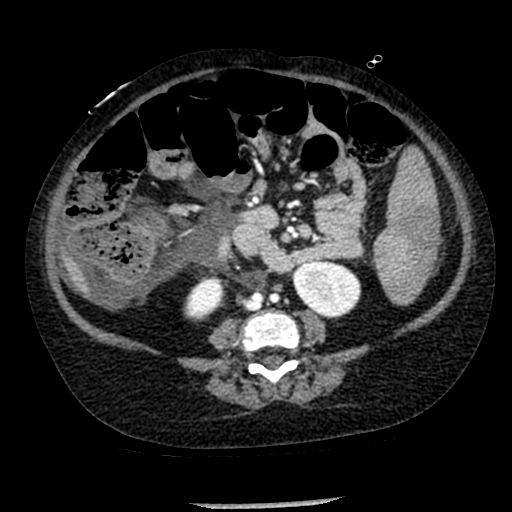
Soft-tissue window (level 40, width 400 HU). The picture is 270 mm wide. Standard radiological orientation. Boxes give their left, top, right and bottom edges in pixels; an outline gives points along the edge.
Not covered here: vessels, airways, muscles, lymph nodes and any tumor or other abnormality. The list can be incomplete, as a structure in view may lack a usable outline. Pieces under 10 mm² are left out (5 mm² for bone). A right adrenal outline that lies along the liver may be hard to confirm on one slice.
Axial CT image, boy, 2 years old, contrast-enhanced.
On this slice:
Liver at outline (61, 249) (63, 249) (66, 252) (81, 271) (90, 290) (89, 297) (80, 291) (70, 280) (61, 258); about 1.6 cm² on this slice. The spleen is at outline (408, 146) (415, 146) (421, 152) (431, 172) (441, 240) (433, 268) (420, 293) (408, 305) (397, 305) (382, 287) (373, 246) (376, 237) (387, 226) (388, 195) (400, 156); about 20.5 cm² on this slice. Small intestine at outline (237, 67) (328, 83) (344, 92) (344, 120) (348, 134) (343, 152) (361, 169) (366, 183) (364, 208) (358, 227) (364, 255) (307, 261) (283, 273) (270, 271) (259, 255) (250, 256) (236, 248) (227, 265) (219, 262) (216, 255) (218, 239) (232, 233) (238, 212) (264, 203) (272, 205) (281, 219) (280, 224) (269, 232) (282, 248) (293, 251) (327, 240) (316, 225) (311, 202) (338, 192) (349, 194) (352, 182) (337, 182) (331, 166) (317, 174) (299, 169) (296, 152) (303, 139) (301, 132) (277, 137) (264, 129) (272, 151) (272, 158) (267, 163) (260, 160) (248, 141) (240, 139) (241, 154) (250, 159) (253, 177) (250, 186) (238, 194) (181, 179) (154, 176) (149, 172) (148, 163) (151, 161) (177, 169) (191, 159) (179, 106) (190, 96) (193, 82); about 62.7 cm² on this slice. Large intestine at outline (178, 81) (190, 86) (189, 94) (177, 106) (181, 136) (189, 157) (177, 166) (157, 158) (151, 159) (118, 218) (119, 221) (127, 220) (140, 207) (154, 204) (166, 214) (175, 231) (167, 239) (159, 237) (155, 240) (148, 273) (137, 283) (123, 283) (101, 267) (68, 251) (66, 240) (69, 232) (62, 215) (65, 188) (77, 163) (106, 128) (126, 112) (136, 109) (149, 96) (165, 92); outline (353, 93) (365, 95) (383, 104) (397, 115) (407, 128) (406, 142) (385, 164) (376, 167) (363, 165) (353, 160) (346, 152) (346, 145) (350, 139) (346, 119) (347, 101); about 49.8 cm² on this slice. Right kidney: left=182, top=279, right=222, bottom=321; about 3.6 cm² on this slice. Left kidney at outline (312, 262) (341, 264) (355, 275) (360, 283) (361, 292) (352, 310) (339, 316) (324, 316) (315, 312) (302, 299) (294, 283) (294, 272) (302, 265); about 8.1 cm² on this slice. Skeleton at left=243, top=313, right=298, bottom=350; outline (291, 360) (295, 360) (297, 362) (296, 366) (293, 369) (285, 372) (276, 381) (270, 380) (259, 372) (251, 373) (248, 369) (250, 364) (255, 363) (260, 364) (266, 369) (273, 371) (285, 362). The outer skin contour is at outline (222, 48) (256, 49) (286, 56) (318, 56) (368, 70) (421, 109) (454, 144) (471, 169) (485, 199) (493, 231) (495, 281) (491, 308) (481, 341) (460, 377) (437, 402) (415, 417) (386, 429) (307, 444) (211, 451) (175, 449) (134, 439) (98, 420) (75, 398) (52, 361) (34, 321) (25, 280) (27, 229) (46, 175) (65, 144) (100, 101) (167, 60) (196, 51).